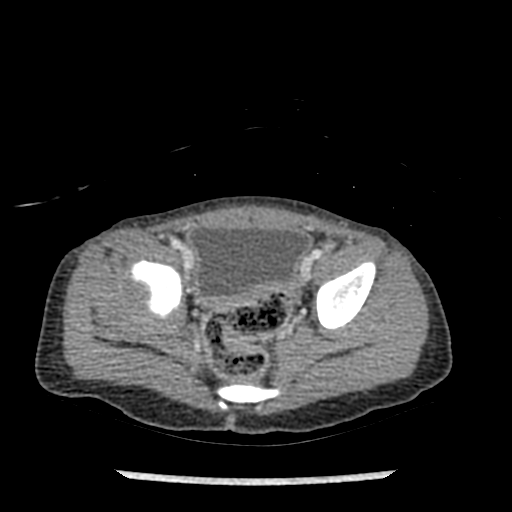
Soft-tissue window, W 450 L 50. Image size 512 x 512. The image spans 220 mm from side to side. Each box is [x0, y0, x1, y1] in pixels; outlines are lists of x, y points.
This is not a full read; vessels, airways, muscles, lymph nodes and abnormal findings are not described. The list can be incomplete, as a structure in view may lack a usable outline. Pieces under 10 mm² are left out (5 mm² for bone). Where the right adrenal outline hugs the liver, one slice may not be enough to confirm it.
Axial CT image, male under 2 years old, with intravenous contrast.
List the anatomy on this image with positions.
The large intestine is at outline 280,288 289,289 295,301 295,311 289,322 275,333 262,338 249,338 238,334 222,306. Urinary bladder: outline 226,222 284,225 308,232 313,244 299,262 299,276 293,286 273,287 236,300 196,303 193,285 195,257 186,232 199,224. Rectum: outline 211,309 218,309 226,316 236,336 253,342 266,351 269,356 269,366 262,379 249,383 229,381 219,378 209,369 204,358 200,320. Bones: [132, 260, 179, 316]; [218, 385, 279, 402]; [316, 262, 375, 328]. The skin surface is at outline 231,196 298,200 379,228 398,240 428,274 443,307 450,335 451,360 442,379 405,403 335,427 307,433 267,435 168,430 141,423 99,401 50,393 36,372 36,349 48,289 64,257 82,242 122,220.